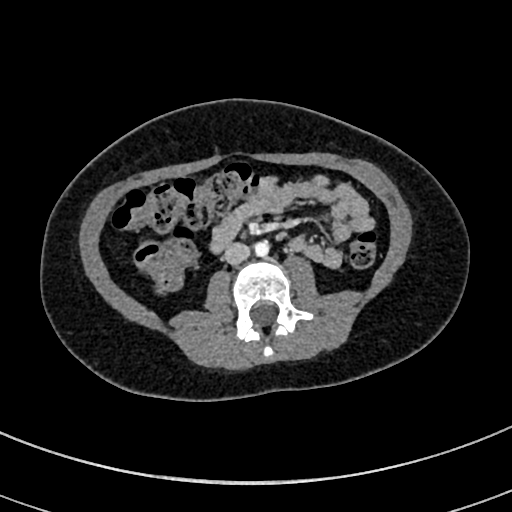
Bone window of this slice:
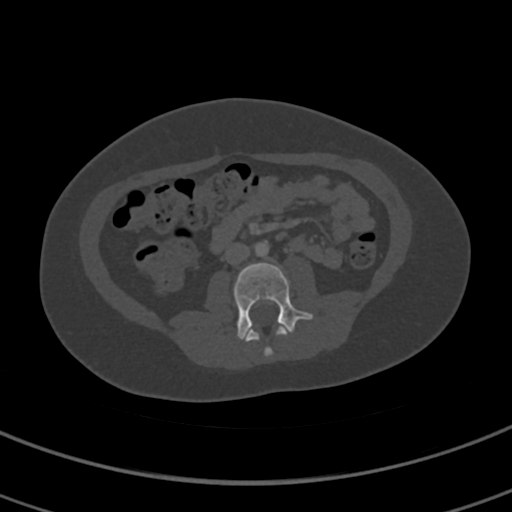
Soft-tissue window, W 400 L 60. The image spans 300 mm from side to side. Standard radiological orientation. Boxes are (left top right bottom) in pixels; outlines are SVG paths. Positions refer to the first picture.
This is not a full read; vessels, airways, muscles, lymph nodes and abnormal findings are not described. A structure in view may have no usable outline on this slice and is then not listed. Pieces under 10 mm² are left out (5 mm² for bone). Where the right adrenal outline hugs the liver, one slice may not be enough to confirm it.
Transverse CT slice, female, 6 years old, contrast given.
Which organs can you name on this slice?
Small bowel and large bowel.
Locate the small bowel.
Outline M255 173L278 176L276 185L279 187L290 181H307L315 174L328 178L330 183L326 187L331 190L341 182H347L368 203L376 224L373 228L353 232L339 243L337 248L343 251L341 265L333 269L327 267L287 245L290 238L303 235L311 246L319 244L324 250L334 246L329 206L315 198L296 197L280 213L249 216L227 247L221 253L213 254L208 248L212 227L243 202L240 198L242 187Z.
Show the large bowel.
Outline M237 160L249 162L253 172L242 185L233 209L214 224L196 232L194 240L201 259L194 268L185 270L183 287L169 295L156 297L131 256L145 239L160 241L162 237L146 226L136 231H118L108 222L110 212L132 188L188 175L200 183L212 172Z; (347 230 377 269).
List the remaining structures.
Bone: outline M260 263L277 266L281 270L288 281L290 303L297 310L310 313L312 317L310 319H298L293 330L285 335L277 334L276 331L281 325L277 321L279 306L270 299H258L252 304L248 313L252 322L251 328L257 332L259 338L246 341L237 335L238 307L234 297V285L239 273L244 268Z; (264 347 272 355)
Body surface (skin): outline M227 98L284 102L332 116L390 142L420 163L438 181L465 225L469 241V268L455 312L426 346L395 365L346 383L221 401H180L126 391L95 374L65 347L48 319L40 291L42 243L57 200L96 155L127 132L166 112Z